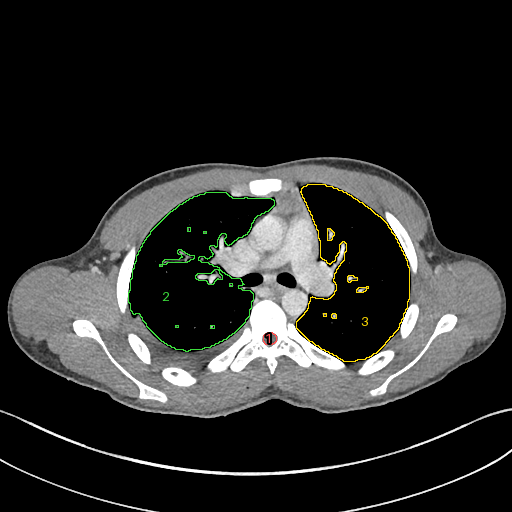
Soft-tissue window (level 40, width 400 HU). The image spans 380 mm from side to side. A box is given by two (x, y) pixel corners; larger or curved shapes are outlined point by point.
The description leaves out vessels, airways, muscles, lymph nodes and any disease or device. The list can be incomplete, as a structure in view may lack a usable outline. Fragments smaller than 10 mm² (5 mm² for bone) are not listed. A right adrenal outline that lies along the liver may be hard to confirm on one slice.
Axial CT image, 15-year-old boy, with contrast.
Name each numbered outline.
1: spinal canal
2: right lung
3: left lung
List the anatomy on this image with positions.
Spinal canal: (263, 332)-(276, 344)
Right lung: outline (205, 192) (226, 192) (233, 198) (271, 198) (274, 205) (254, 219) (247, 234) (227, 245) (224, 241) (226, 235) (222, 233) (217, 246) (209, 247) (212, 256) (198, 258) (219, 267) (232, 278) (240, 278) (244, 284) (238, 287) (250, 290) (253, 300) (249, 316) (234, 333) (210, 347) (185, 351) (161, 341) (138, 313) (132, 313) (128, 292) (136, 255) (150, 231) (179, 204) with a hole (179, 249) (194, 257) (186, 262) (162, 263) (165, 259) (179, 259) (182, 256) (177, 252) with a hole (215, 269) (222, 278) (217, 278) (212, 284) (195, 277) (198, 273) (211, 273); 77.7 cm²
Left lung: outline (307, 184) (332, 186) (370, 208) (387, 223) (407, 260) (409, 299) (403, 318) (385, 344) (365, 359) (343, 361) (309, 341) (296, 328) (296, 321) (307, 309) (310, 297) (327, 299) (334, 293) (334, 273) (346, 250) (343, 241) (330, 264) (320, 257) (318, 231) (300, 192) with a hole (328, 228) (334, 233) (330, 240) (327, 239); 71.9 cm²
Thymus: (272, 185)-(304, 214); 3.7 cm²
Esophagus: (266, 283)-(284, 294)
Bones: outline (78, 319) (86, 319) (91, 322) (97, 330) (105, 348) (111, 357) (132, 377) (143, 384) (163, 393) (166, 397) (165, 401) (160, 401) (158, 399) (141, 398) (139, 396) (140, 389) (137, 384) (122, 372) (110, 359) (103, 346) (94, 338) (88, 336) (79, 336) (74, 331) (73, 323); outline (132, 249) (134, 251) (134, 257) (129, 276) (126, 305) (125, 309) (121, 311) (117, 302) (117, 279) (120, 268) (125, 258); outline (130, 334) (137, 336) (145, 344) (149, 352) (149, 363) (145, 363) (142, 361) (132, 349) (128, 340) (128, 336); (162, 367)-(195, 386); outline (263, 300) (270, 300) (276, 304) (285, 315) (287, 325) (292, 324) (303, 338) (339, 360) (343, 366) (330, 369) (312, 362) (304, 367) (282, 354) (275, 358) (277, 363) (273, 373) (270, 372) (267, 358) (262, 356) (255, 357) (239, 371) (232, 370) (229, 365) (221, 371) (212, 371) (208, 366) (210, 362) (231, 346) (246, 328) (252, 329) (250, 323) (252, 310) with a hole (267, 331) (277, 336) (277, 341) (270, 347) (261, 340); (249, 179)-(280, 195); outline (386, 350) (392, 351) (393, 357) (382, 368) (369, 374) (362, 374) (359, 372) (363, 365) (370, 358); outline (446, 314) (452, 314) (456, 317) (457, 319) (455, 325) (449, 331) (438, 334) (429, 343) (427, 348) (420, 357) (411, 366) (393, 377) (388, 382) (385, 389) (386, 390) (383, 393) (378, 392) (374, 395) (370, 393) (372, 390) (378, 388) (391, 375) (395, 374) (404, 368) (420, 354) (428, 343) (437, 323) (442, 316); outline (386, 213) (391, 214) (407, 232) (416, 254) (417, 267) (415, 271) (412, 269) (410, 261) (398, 237) (388, 222) (386, 218); (401, 304)-(418, 337)
Skin surface: outline (318, 157) (360, 160) (396, 174) (420, 196) (433, 230) (445, 246) (477, 258) (493, 270) (503, 288) (505, 312) (497, 335) (483, 352) (435, 383) (383, 405) (329, 413) (271, 399) (225, 415) (196, 417) (143, 411) (125, 405) (97, 389) (43, 367) (17, 344) (8, 321) (8, 303) (18, 279) (37, 264) (66, 256) (80, 248) (114, 202) (138, 183) (167, 170) (196, 164) (272, 166)